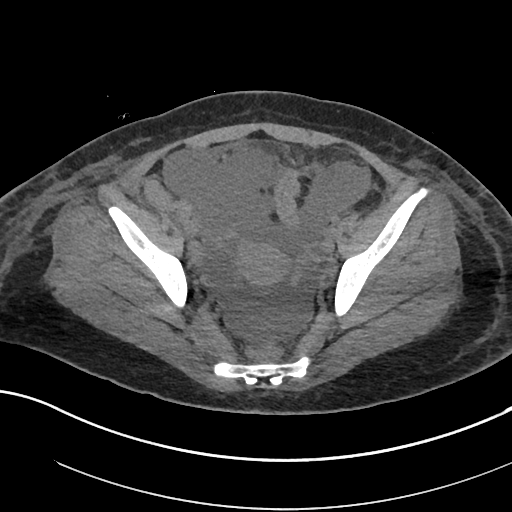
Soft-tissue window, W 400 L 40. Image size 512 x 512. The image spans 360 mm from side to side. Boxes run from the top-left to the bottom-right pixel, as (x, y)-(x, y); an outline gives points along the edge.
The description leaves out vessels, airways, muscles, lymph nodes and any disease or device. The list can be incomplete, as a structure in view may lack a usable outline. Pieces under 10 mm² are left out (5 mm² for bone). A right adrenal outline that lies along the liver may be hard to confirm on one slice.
Pediatric CT, axial slice, 15 y, girl.
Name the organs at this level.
Gonad, small bowel, large bowel, uterus with cervix and rectum.
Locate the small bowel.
Outline (178, 201) (181, 201) (188, 205) (195, 217) (204, 248) (204, 262) (202, 267) (200, 268) (190, 267) (186, 258) (184, 234) (174, 217) (174, 207).
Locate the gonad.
At (143, 178)-(174, 210).
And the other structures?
- Large bowel: (224, 232)-(239, 239); outline (305, 165) (309, 166) (312, 173) (312, 178) (310, 179) (304, 174) (298, 177) (301, 185) (301, 190) (299, 195) (295, 197) (295, 202) (300, 222) (298, 227) (292, 228) (284, 224) (278, 216) (275, 204) (274, 189) (276, 184) (284, 176) (288, 168) (296, 170)
- Uterus with cervix: (236, 238)-(292, 285)
- Rectum: (244, 343)-(283, 362)
- Bone: outline (111, 207) (120, 209) (155, 246) (179, 261) (186, 280) (186, 296) (183, 305) (179, 306) (173, 302) (154, 273) (124, 241) (110, 215) (109, 209); outline (303, 357) (307, 358) (308, 360) (305, 368) (305, 373) (300, 377) (285, 375) (278, 384) (272, 383) (270, 379) (279, 376) (279, 373) (272, 373) (264, 376) (247, 373) (246, 375) (249, 378) (255, 378) (256, 380) (254, 383) (249, 384) (241, 375) (237, 377) (227, 377) (218, 375) (214, 370) (216, 365) (220, 363) (231, 365) (240, 364) (244, 366) (293, 364); outline (421, 189) (424, 189) (426, 193) (415, 205) (395, 243) (372, 268) (346, 312) (339, 315) (335, 308) (335, 292) (345, 261) (365, 251) (375, 241) (396, 210) (411, 195)
- Body surface (skin): outline (240, 90) (291, 92) (350, 104) (378, 114) (440, 148) (510, 210) (511, 355) (464, 379) (406, 399) (339, 413) (247, 415) (164, 401) (115, 385) (29, 347) (0, 342) (1, 195) (87, 142) (127, 122) (149, 118) (199, 98)